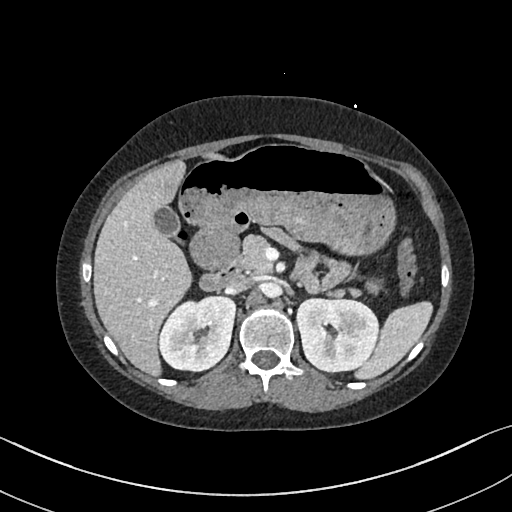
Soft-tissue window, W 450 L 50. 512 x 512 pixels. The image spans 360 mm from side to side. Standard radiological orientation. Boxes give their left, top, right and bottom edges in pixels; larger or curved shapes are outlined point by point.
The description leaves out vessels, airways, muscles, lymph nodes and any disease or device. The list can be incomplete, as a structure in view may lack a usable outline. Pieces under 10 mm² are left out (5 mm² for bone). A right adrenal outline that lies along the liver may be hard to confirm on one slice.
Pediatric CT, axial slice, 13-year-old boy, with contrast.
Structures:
Spinal canal: left=254, top=350, right=277, bottom=368. Liver: outline (175, 160) (181, 160) (185, 170) (173, 198) (153, 207) (149, 221) (159, 236) (179, 248) (191, 279) (159, 326) (156, 345) (160, 373) (153, 376) (130, 360) (105, 326) (96, 304) (94, 263) (102, 227) (116, 205) (140, 179); left=202, top=153, right=225, bottom=158. Gallbladder at left=151, top=205, right=180, bottom=236. Spleen at outline (423, 301) (429, 302) (432, 310) (425, 328) (412, 347) (385, 371) (373, 377) (358, 379) (355, 373) (373, 354) (388, 316) (395, 310). Stomach: outline (272, 144) (328, 149) (363, 161) (385, 182) (393, 197) (396, 220) (385, 245) (368, 255) (348, 255) (321, 241) (297, 240) (282, 225) (250, 222) (242, 233) (237, 233) (224, 227) (191, 224) (183, 219) (178, 208) (178, 191) (184, 177) (196, 164) (207, 159) (233, 158) (257, 146). The pancreas is at left=242, top=234, right=273, bottom=274; left=325, top=288, right=361, bottom=298. Duodenum at outline (201, 228) (223, 229) (239, 237) (239, 251) (242, 255) (240, 262) (241, 271) (230, 283) (221, 289) (206, 291) (199, 286) (199, 279) (208, 270) (197, 265) (192, 260) (188, 248) (191, 239). The small intestine is at outline (260, 226) (270, 228) (276, 226) (299, 245) (314, 248) (322, 255) (343, 260) (351, 264) (361, 274) (381, 275) (383, 277) (381, 293) (379, 295) (367, 293) (364, 282) (355, 279) (351, 275) (348, 275) (327, 291) (310, 292) (299, 279) (292, 280) (290, 278) (297, 260) (295, 252) (263, 233). The large intestine is at left=174, top=229, right=189, bottom=246; left=396, top=226, right=417, bottom=299. The right kidney is at outline (207, 296) (224, 296) (235, 304) (227, 350) (206, 370) (190, 371) (173, 367) (163, 358) (159, 348) (164, 324) (180, 305) (189, 301) (198, 303). Left kidney: outline (310, 298) (354, 300) (374, 313) (378, 325) (377, 340) (372, 352) (361, 365) (346, 371) (332, 372) (320, 369) (308, 360) (296, 315) (301, 304). Skeleton at left=83, top=264, right=91, bottom=280; left=104, top=336, right=117, bottom=353; left=159, top=379, right=175, bottom=385; outline (261, 309) (275, 310) (290, 322) (293, 343) (289, 353) (289, 361) (294, 367) (301, 370) (301, 373) (292, 374) (288, 377) (284, 372) (272, 375) (265, 390) (259, 374) (251, 374) (246, 368) (241, 367) (241, 364) (246, 360) (240, 341) (242, 324) (248, 316) with a hole (260, 349) (273, 350) (280, 357) (280, 362) (269, 370) (260, 369) (250, 360) (252, 354); left=348, top=382, right=365, bottom=389; left=408, top=343, right=422, bottom=359; left=442, top=266, right=448, bottom=285. Outer skin contour: outline (243, 95) (316, 98) (354, 108) (381, 120) (422, 153) (446, 182) (461, 208) (473, 251) (473, 294) (465, 329) (441, 374) (423, 392) (393, 411) (368, 421) (322, 429) (218, 431) (169, 425) (131, 410) (110, 395) (82, 366) (66, 339) (56, 296) (56, 262) (64, 227) (86, 186) (132, 136) (159, 116) (197, 100).